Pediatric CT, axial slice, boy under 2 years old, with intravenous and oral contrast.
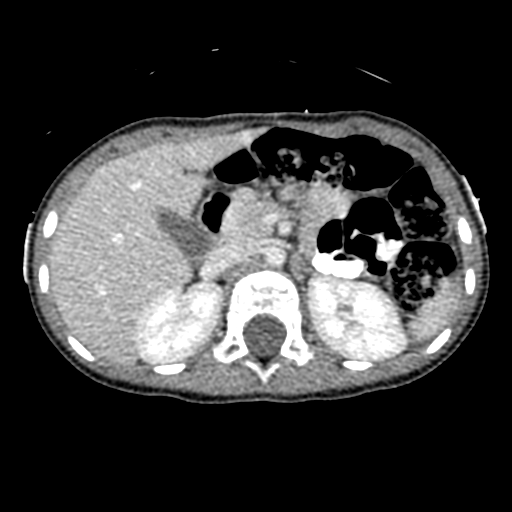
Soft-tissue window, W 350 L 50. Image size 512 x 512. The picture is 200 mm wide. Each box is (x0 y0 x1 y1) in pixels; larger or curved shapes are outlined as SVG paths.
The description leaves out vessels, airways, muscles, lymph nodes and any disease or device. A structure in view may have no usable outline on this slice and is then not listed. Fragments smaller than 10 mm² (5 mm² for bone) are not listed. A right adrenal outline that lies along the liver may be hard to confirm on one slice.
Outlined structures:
Spinal canal: outline M263 313L271 314L279 318L287 331L286 339L281 347L275 353L266 357H261L252 353L246 347L241 334V330L245 323L254 316Z
Liver: outline M262 126L267 127L200 175L199 182L203 188L190 214L168 207L151 211L154 222L183 254L193 275L184 286L163 285L137 310L131 325V342L137 365L132 369L123 368L94 354L64 323L50 282V254L56 229L64 211L91 173L107 162L150 146Z
Gallbladder: outline M161 209H169L189 217L215 238V246L195 271L192 269L185 253L166 234L156 221L153 212Z
Spleen: outline M458 272L462 275V297L452 319L432 338L418 344H412L408 332L417 315L439 293L445 281Z
Pancreas: outline M255 201H269L278 204L288 210L289 216L284 217L274 212L265 213L261 219L272 228L271 234L267 236L256 239H234L229 237L226 233V225L232 212L240 205Z
Duodenum: outline M244 186L252 188L256 192L257 198L240 203L232 209L224 226V233L226 236L224 238H219L209 233L197 220L199 208L208 193L212 190L218 189L228 193Z
Small intestine: outline M287 182L322 185L361 196H378L387 201L405 237L377 282L328 275L310 264L298 244V209L291 201L279 199L275 193L278 185Z
Large intestine: outline M282 125L330 137L351 134L376 136L409 153L425 167L447 207L451 241L458 264L437 293L415 314L408 327L383 285L391 263L407 239L386 198L374 193L296 180L219 187L203 184V176L216 164L268 130Z
Right kidney: outline M202 281L213 282L223 291L219 316L208 339L197 351L183 359L159 364L143 361L134 345V324L142 307L165 287L186 289Z
Left kidney: outline M314 274L369 282L380 288L397 310L408 340L405 349L393 357L375 361L353 359L331 350L318 337L310 320L308 284Z
Bones: (39 265 48 291); (43 211 57 236); (68 336 93 360); (154 363 184 374); outline M266 270L282 275L293 284L298 298L301 337L312 356L299 365L294 359L282 355L281 347L287 335L285 324L271 313L259 312L242 327L247 352L229 362L220 361L215 357L214 349L227 334L228 313L235 285L249 274Z; (246 362 278 380); (344 360 371 370); (427 329 450 353); (458 218 471 243); (465 269 474 293)
Skin surface: outline M348 110L381 114L418 131L458 170L479 204L489 257L487 294L472 329L440 365L404 385L342 399L203 404L108 387L83 374L56 349L42 329L30 300L23 270L24 243L32 217L46 190L79 153L106 134L151 117Z